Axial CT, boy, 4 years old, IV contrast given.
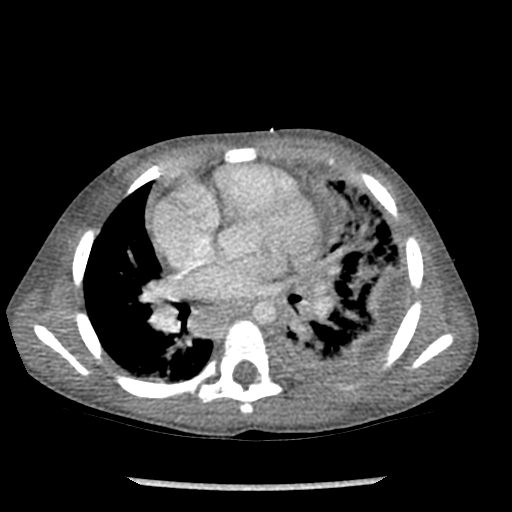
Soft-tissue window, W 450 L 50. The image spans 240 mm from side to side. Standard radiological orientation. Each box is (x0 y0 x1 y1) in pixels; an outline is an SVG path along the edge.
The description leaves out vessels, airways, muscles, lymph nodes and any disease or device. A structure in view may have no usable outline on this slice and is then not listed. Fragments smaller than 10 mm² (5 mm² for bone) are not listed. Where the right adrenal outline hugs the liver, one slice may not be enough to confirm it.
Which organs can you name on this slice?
Vertebral canal, right lung, left lung, heart and esophagus.
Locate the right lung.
Outline M146 184L149 190L143 206V227L158 267L153 274L143 277L139 292L134 296L150 310L145 323L171 342L159 356L163 364L145 370L141 365L129 367L120 363L105 349L88 314L84 276L94 242L107 220L123 201Z with a hole M128 243L138 269L127 258L125 246Z; outline M196 341H206L211 344V349L207 359L195 374L189 377H182L179 375L175 376L171 363L174 356L177 354L183 357L190 349L194 347Z.
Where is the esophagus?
Outline M236 303H242L247 306V311L244 315L221 328H215L207 325L206 322L209 311L217 307Z.
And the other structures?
Vertebral canal: outline M242 361L250 362L257 369L258 377L255 383L250 385H241L234 381L232 377L234 369Z
Left lung: outline M338 185H342L344 190L350 195L367 196L381 213L389 226L393 241L397 247V259L394 264L390 263L379 266L367 261L366 254L372 246V243L368 239V222L364 217H361L357 211L353 210L344 197L335 189Z
Heart: outline M244 162L278 164L302 182L311 194L321 219V253L297 280L277 293L223 302L191 299L175 285L158 256L151 208L168 189L193 172Z
Bone: outline M35 325L43 326L50 332L60 344L86 369L88 373H80L59 352L44 343L34 331Z; outline M88 231H91L93 233V239L83 274L79 283L76 284L72 270L74 255L80 240Z; outline M78 314H83L86 316L97 337L100 347V354L98 358L89 350L82 339L76 321V316Z; outline M213 361L215 362L214 372L201 380L192 392L183 391L161 398L141 397L124 389L117 380L119 376L152 383L178 384L195 378Z; (128 166 161 192); outline M245 320L256 326L261 334L267 355L269 380L281 389L276 394L249 401L252 409L250 412L241 410L240 407L245 402L238 399L217 397L204 401L199 396L202 385L214 384L220 379V366L226 351V337L229 329L234 324Z with a hole M242 359L253 362L261 374L259 378L261 381L258 384H252L246 391L232 379L233 368Z; (225 148 255 162); outline M363 174L371 176L386 189L394 201L396 207L395 216L371 192L362 178Z; outline M417 302L420 305V313L414 332L400 355L389 365H386L388 361V352L395 335L408 310Z; outline M409 238H413L416 241L421 253L423 274L419 287H415L411 283L408 273L406 259V242Z; outline M446 334H449L452 337L450 344L417 367H413L414 362L420 355L438 338Z
Body surface (skin): outline M285 128L325 130L358 142L393 168L417 196L457 269L476 317L478 339L475 354L457 381L416 407L364 425L317 433H250L210 439L192 437L87 407L53 391L33 376L12 333L9 304L60 216L94 178L127 154L164 140L196 134Z